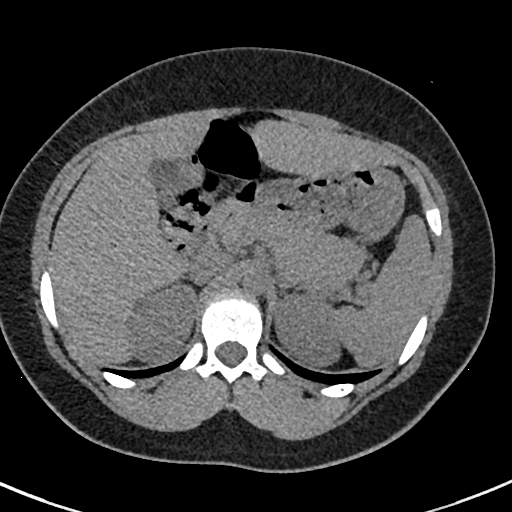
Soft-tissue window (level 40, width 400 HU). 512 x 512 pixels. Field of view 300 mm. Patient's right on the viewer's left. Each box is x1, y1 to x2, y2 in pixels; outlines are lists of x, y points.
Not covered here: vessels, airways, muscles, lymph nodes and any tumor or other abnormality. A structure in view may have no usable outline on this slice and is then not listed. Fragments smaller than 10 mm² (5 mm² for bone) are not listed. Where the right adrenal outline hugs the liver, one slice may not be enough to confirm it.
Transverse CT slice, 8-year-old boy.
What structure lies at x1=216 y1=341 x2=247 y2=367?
Spinal canal.
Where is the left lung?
Outline [279, 354, 306, 370, 318, 372, 320, 374, 332, 374, 335, 376, 337, 374, 370, 373, 371, 376, 362, 381, 356, 381, 354, 383, 323, 383, 321, 381, 309, 379, 307, 377, 299, 375, 279, 357]; 2.7 cm².
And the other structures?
- Liver: outline [200, 122, 206, 123, 207, 128, 190, 151, 156, 157, 145, 165, 158, 206, 155, 228, 176, 254, 181, 272, 172, 282, 145, 293, 133, 306, 127, 323, 130, 354, 126, 359, 115, 362, 90, 359, 68, 337, 54, 299, 52, 244, 62, 213, 88, 170, 110, 147, 149, 132]; outline [264, 120, 294, 122, 369, 140, 388, 149, 394, 161, 314, 176, 280, 169, 262, 158, 254, 139, 254, 126]; 87.0 cm²
- Right lung: outline [173, 362, 177, 362, 175, 366, 166, 371, 161, 371, 154, 375, 148, 375, 146, 377, 128, 377, 119, 373, 120, 371, 136, 372, 138, 370, 149, 370, 151, 368, 165, 366]; 1.3 cm²
- Right kidney: outline [176, 284, 188, 284, 196, 295, 189, 336, 177, 352, 165, 359, 153, 362, 140, 359, 132, 350, 130, 325, 134, 312, 146, 297]; 13.6 cm²
- Gallbladder: x1=148 y1=157 x2=181 y2=185; 2.7 cm²
- Small intestine: outline [190, 154, 193, 154, 199, 163, 200, 180, 195, 184, 188, 185, 181, 189, 171, 198, 169, 205, 166, 208, 161, 208, 157, 188, 168, 188, 178, 182, 184, 171, 182, 157]; 3.2 cm²
- Large intestine: outline [216, 117, 231, 117, 249, 132, 262, 168, 257, 177, 230, 176, 225, 179, 217, 193, 213, 212, 202, 219, 182, 257, 161, 234, 157, 220, 180, 193, 202, 182, 204, 172, 196, 149, 207, 134, 210, 121]; 19.5 cm²
- Duodenum: outline [206, 220, 209, 220, 209, 224, 213, 231, 216, 244, 208, 249, 196, 261, 192, 271, 187, 274, 183, 271, 184, 259, 198, 230]; x1=232 y1=180 x2=257 y2=203; 4.4 cm²
- Pancreas: outline [234, 202, 290, 224, 352, 242, 363, 249, 363, 262, 357, 272, 330, 295, 319, 296, 299, 289, 280, 276, 276, 260, 264, 242, 255, 241, 244, 247, 235, 247, 218, 238, 212, 224, 214, 216, 221, 206]; 24.4 cm²
- Stomach: outline [375, 167, 386, 168, 400, 179, 405, 200, 403, 211, 392, 228, 368, 241, 360, 239, 343, 223, 328, 229, 302, 225, 258, 204, 262, 184, 269, 180, 313, 179]; 25.3 cm²
- Left kidney: outline [291, 293, 302, 294, 332, 308, 340, 355, 331, 365, 326, 367, 309, 365, 292, 356, 281, 345, 275, 329, 274, 308, 282, 296]; 13.0 cm²
- Spleen: outline [409, 214, 416, 214, 423, 220, 429, 239, 432, 269, 427, 299, 399, 352, 383, 363, 361, 366, 338, 333, 336, 312, 344, 306, 358, 311, 366, 307, 378, 274, 398, 241, 404, 219]; 26.6 cm²
- Bones: outline [45, 273, 47, 273, 49, 276, 51, 283, 55, 320, 57, 324, 56, 325, 54, 325, 47, 317, 41, 302, 40, 285, 42, 276]; outline [105, 372, 115, 374, 134, 383, 130, 387, 126, 388, 117, 387, 112, 385, 105, 378]; outline [197, 343, 201, 344, 202, 347, 202, 354, 199, 360, 193, 367, 188, 369, 182, 369, 180, 367, 181, 364, 190, 350]; outline [230, 299, 250, 303, 259, 312, 261, 333, 255, 347, 255, 360, 266, 370, 259, 379, 255, 379, 251, 373, 245, 370, 229, 381, 219, 370, 204, 377, 196, 369, 204, 365, 208, 357, 208, 348, 202, 332, 202, 318, 212, 303] with a hole [227, 339, 237, 340, 248, 351, 245, 359, 234, 368, 225, 366, 214, 355, 215, 347]; x1=263 y1=354 x2=283 y2=374; x1=322 y1=384 x2=353 y2=397; outline [423, 317, 426, 320, 426, 326, 423, 337, 415, 351, 404, 362, 400, 363, 400, 356, 412, 332, 418, 322]; x1=426 y1=208 x2=441 y2=234
- Skin surface: outline [239, 46, 299, 50, 328, 56, 377, 74, 410, 93, 439, 121, 457, 147, 481, 195, 493, 237, 495, 279, 489, 320, 479, 345, 459, 375, 426, 414, 392, 442, 356, 459, 310, 471, 269, 473, 226, 465, 153, 461, 98, 445, 69, 427, 43, 401, 1, 339, 1, 202, 33, 155, 80, 107, 136, 70, 180, 54]